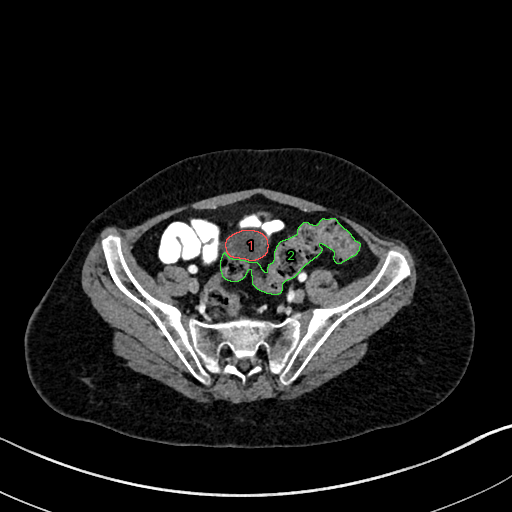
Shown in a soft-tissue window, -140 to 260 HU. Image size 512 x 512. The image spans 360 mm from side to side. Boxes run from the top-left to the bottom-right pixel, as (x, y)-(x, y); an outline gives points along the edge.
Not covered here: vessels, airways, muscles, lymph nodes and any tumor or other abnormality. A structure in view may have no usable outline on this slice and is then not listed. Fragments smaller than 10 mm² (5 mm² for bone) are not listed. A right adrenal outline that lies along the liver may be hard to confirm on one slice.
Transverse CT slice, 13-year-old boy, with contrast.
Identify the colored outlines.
1: urinary bladder
2: large intestine
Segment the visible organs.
- Small intestine: outline (191, 218) (207, 220) (220, 228) (219, 248) (216, 260) (210, 265) (204, 265) (202, 263) (202, 254) (200, 253) (191, 259) (178, 258) (172, 263) (162, 262) (158, 252) (165, 229) (174, 221) (183, 222) (189, 226) (191, 224); outline (261, 211) (270, 213) (272, 216) (272, 220) (281, 220) (284, 224) (284, 227) (280, 230) (272, 232) (268, 237) (265, 231) (258, 226) (240, 227) (238, 225) (238, 221) (244, 216)
- Rectum: outline (218, 272) (221, 276) (220, 283) (222, 287) (229, 293) (239, 295) (239, 309) (236, 316) (224, 316) (215, 319) (212, 318) (206, 311) (203, 303) (203, 290) (207, 282)
- Large intestine: outline (322, 218) (335, 218) (360, 243) (355, 255) (336, 263) (333, 259) (334, 252) (320, 243) (321, 252) (294, 277) (286, 280) (278, 294) (257, 289) (252, 284) (250, 269) (238, 281) (230, 281) (222, 276) (220, 260) (224, 252) (233, 259) (257, 262) (266, 272) (280, 241) (295, 235) (303, 222) (316, 225)
- Urinary bladder: outline (241, 230) (258, 231) (266, 237) (268, 247) (265, 255) (255, 260) (248, 260) (244, 258) (230, 256) (227, 253) (225, 247) (226, 239) (232, 234)
- Bones: outline (108, 236) (119, 238) (125, 263) (141, 287) (153, 298) (173, 306) (179, 311) (179, 320) (187, 340) (200, 366) (209, 376) (209, 384) (203, 383) (189, 370) (149, 312) (116, 285) (110, 274) (102, 244) (102, 241); outline (288, 318) (299, 323) (299, 337) (278, 372) (274, 372) (269, 367) (268, 355) (263, 344) (256, 347) (253, 355) (238, 357) (225, 342) (218, 347) (221, 356) (216, 361) (218, 369) (212, 371) (196, 350) (190, 331) (191, 320) (209, 325) (248, 320) (277, 326); (225, 365)-(244, 379); (250, 366)-(260, 373); outline (391, 251) (404, 257) (409, 273) (382, 296) (346, 316) (331, 331) (299, 373) (287, 384) (282, 383) (280, 375) (307, 333) (314, 310) (337, 307) (358, 296) (376, 278)
- Skin surface: outline (274, 148) (317, 150) (355, 164) (394, 192) (436, 233) (463, 283) (473, 313) (471, 356) (454, 389) (437, 405) (403, 424) (343, 441) (306, 447) (238, 449) (155, 443) (76, 421) (50, 407) (38, 394) (28, 375) (24, 354) (25, 331) (34, 309) (89, 222) (146, 179) (183, 159) (219, 150)